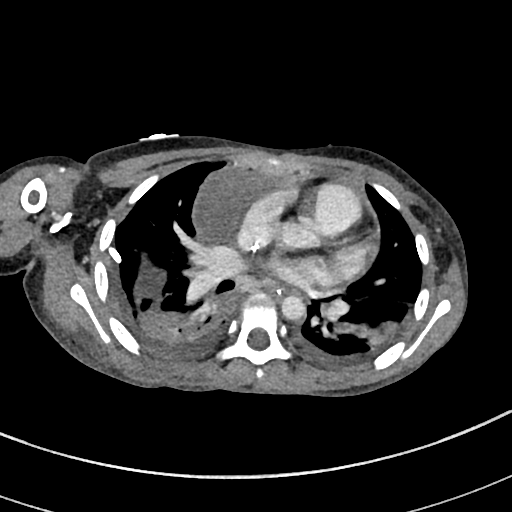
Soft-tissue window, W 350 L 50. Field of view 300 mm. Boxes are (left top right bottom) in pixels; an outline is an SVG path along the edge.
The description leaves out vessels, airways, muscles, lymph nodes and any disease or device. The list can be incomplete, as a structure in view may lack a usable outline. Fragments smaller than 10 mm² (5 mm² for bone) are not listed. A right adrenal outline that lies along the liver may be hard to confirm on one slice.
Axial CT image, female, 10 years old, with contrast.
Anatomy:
| Label | Position |
|---|---|
| Right lung | outline M203 162L216 167L197 186L189 213L192 233L186 232L175 218L171 221V229L185 254L184 260L181 261L171 249V266L166 267L148 249L135 247L133 251L138 258L135 274L131 278L123 275L120 270L122 257L116 248L118 227L138 201L161 180L187 166Z |
| Heart | outline M329 181L345 184L367 200L378 220L379 245L373 262L361 277L350 281L339 293L315 299L260 269L242 253L237 240L250 206L259 198Z |
| Spinal canal | outline M258 328L266 332L269 342L268 345L262 349L254 348L248 342V337L250 333Z |
| Esophagus | (268 283 288 302) |
| Left lung | outline M306 323H308L309 327L315 334H318L325 340L338 342L342 336H351L356 340L362 342L366 346V348L362 351H350L345 353H332L327 351L310 340L302 332V329Z; outline M368 188H372L403 219L413 237L421 266L415 299L392 301L405 307L402 316L390 317L376 323L369 319L351 321L347 317L354 304L371 298L370 293L363 294L351 287L371 270L382 248V226L368 196Z with a hole M382 276L388 278L385 284L387 289L373 293L370 290V282Z |
| Bones | outline M35 178H39L44 184L46 190V201L40 210L36 212H28L22 206L20 198L23 189L30 181Z; outline M76 284H78L84 291L93 314L101 328L109 338V341H104L88 312L82 305L72 298L70 290Z; outline M98 262H100L104 266L107 276V291L105 298L103 300L98 295L94 279V270Z; outline M109 220H112L114 222L115 227L111 241L102 250L99 245L100 236L103 227Z; outline M111 318L117 320L135 340L138 345L137 353L129 350L122 345L114 335L110 327Z; outline M152 176L157 177L155 182L138 199L131 203L129 201V198L134 190L141 183Z; outline M254 307L272 308L274 310L276 324L275 333L280 345L289 354L287 358L274 357L262 364H256L244 356L239 355L225 358L222 356L223 352L227 348L233 346L238 340L245 309Z with a hole M256 326L264 328L270 337V345L261 351L251 349L246 343L248 332Z; (230 323 235 331); (256 370 262 377); (280 327 285 335); (374 185 399 208); outline M443 300H447L450 303V308L432 324L415 349L408 356L403 357L400 354L388 366L378 369L376 367L375 361L386 350L402 342L404 345L402 350L403 353L416 341L429 323L434 314L435 309Z; outline M423 290H427L428 292V302L423 315L419 319H417L414 307L419 294Z; (416 235 428 263) |
| Skin surface | outline M187 136L224 138L275 148L354 146L375 152L399 166L442 205L460 234L465 251L468 289L465 312L456 331L440 349L405 377L367 393L341 397L143 387L101 373L76 359L37 319L20 281L12 276H1V170L41 156L84 159L134 141L150 143Z |